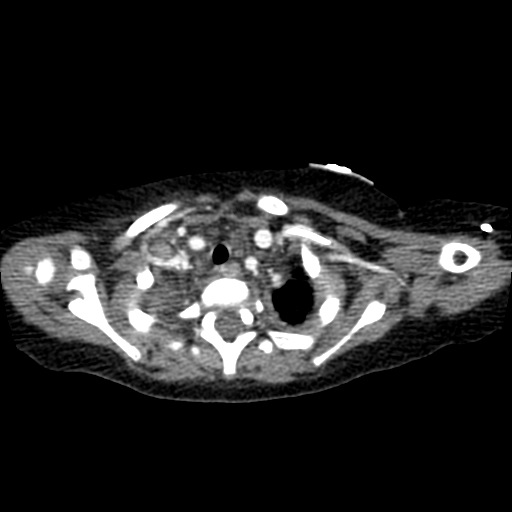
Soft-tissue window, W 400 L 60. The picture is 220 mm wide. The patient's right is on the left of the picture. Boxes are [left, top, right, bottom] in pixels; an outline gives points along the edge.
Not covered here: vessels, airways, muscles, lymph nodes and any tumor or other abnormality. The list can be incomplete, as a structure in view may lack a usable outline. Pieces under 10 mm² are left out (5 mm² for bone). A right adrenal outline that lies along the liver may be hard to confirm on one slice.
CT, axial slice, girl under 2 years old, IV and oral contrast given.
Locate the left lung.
At [272, 268, 312, 323].
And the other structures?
Spinal canal: [215, 312, 242, 336]
Esophagus: [213, 260, 240, 276]
Bones: [36, 259, 54, 283]; outline 85,274 91,274 94,277 94,286 107,323 120,337 138,350 140,356 137,359 128,355 96,325 74,315 69,309 68,305 72,300 76,298 82,299 84,297 79,290 73,288 68,289 67,286 72,278; [72, 249, 89, 269]; outline 169,204 172,204 175,207 167,215 133,236 129,237 126,235 130,226 138,218 156,208; [128, 307, 154, 332]; [136, 267, 153, 289]; [180, 303, 199, 317]; outline 209,312 214,312 214,329 225,342 232,343 239,335 246,332 255,333 253,338 240,351 235,361 235,370 233,373 226,374 224,372 223,359 220,353 210,342 200,335 199,331 203,328 202,320 204,316; [202, 278, 248, 306]; [239, 306, 252, 324]; [258, 196, 286, 212]; [259, 340, 272, 353]; [269, 331, 313, 349]; outline 373,301 377,301 385,306 384,312 381,317 369,324 360,327 353,332 348,339 324,360 317,365 315,364 313,360 335,346 346,336 358,322 367,306; [319, 294, 339, 325]; [439, 242, 480, 272]
Skin surface: outline 310,164 347,168 401,202 438,198 466,200 491,204 508,213 511,272 507,299 510,303 495,329 475,341 447,347 330,389 241,403 153,397 96,376 49,369 30,358 18,345 1,304 4,300 0,273 1,229 77,198 161,178 198,172